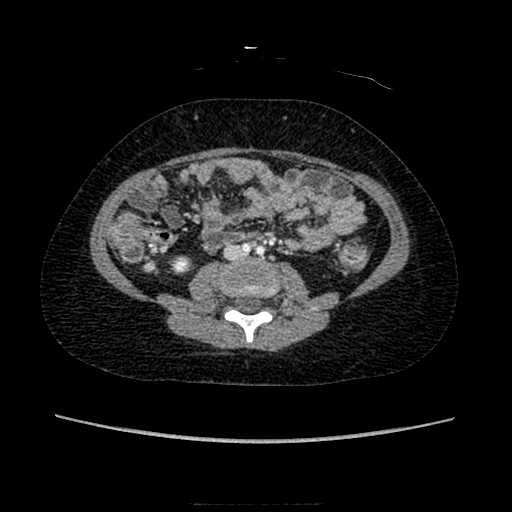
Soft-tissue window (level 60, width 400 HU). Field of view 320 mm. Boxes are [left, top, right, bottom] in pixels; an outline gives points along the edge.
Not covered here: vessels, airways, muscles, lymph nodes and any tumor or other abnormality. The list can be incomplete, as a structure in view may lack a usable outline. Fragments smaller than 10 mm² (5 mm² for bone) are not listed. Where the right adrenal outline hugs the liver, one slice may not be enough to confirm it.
Axial CT image, 7-year-old girl, with intravenous contrast.
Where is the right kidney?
At [173, 256, 189, 272].
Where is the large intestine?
Outline 127,207 132,208 139,214 143,229 144,256 140,261 133,263 126,262 120,253 110,243 107,237 108,228 118,212 122,208; outline 352,237 356,237 363,240 369,250 369,257 367,262 363,268 357,271 348,271 344,269 338,258 338,252 341,246 349,238.
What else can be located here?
- Small intestine: outline 157,173 162,175 168,185 168,191 158,201 157,209 154,212 144,212 131,206 126,200 130,192 139,184; [142, 260, 156, 272]; outline 146,227 156,227 168,230 175,237 167,244 150,243 146,240 145,237 144,230; outline 166,204 174,204 176,206 179,214 185,221 183,225 175,229 171,229 168,226 160,213 161,207; outline 221,157 260,160 279,176 291,168 314,168 336,175 349,182 355,197 365,203 363,213 367,220 352,232 338,236 330,245 308,252 290,249 285,240 298,241 300,237 295,232 296,228 311,224 312,219 290,222 280,212 271,221 251,217 224,228 228,231 257,230 261,237 226,243 211,256 200,240 202,204 215,197 224,203 221,207 223,212 244,209 250,201 242,192 250,186 257,188 260,181 254,177 239,185 234,184 220,167 213,170 205,185 191,173 186,185 179,185 175,180 191,162
- Bones: outline 232,309 244,315 255,315 262,311 266,311 271,315 272,318 267,322 259,324 254,329 252,340 249,342 246,339 246,333 244,329 237,322 230,321 225,318 224,316 226,312
- Skin surface: outline 208,98 292,98 329,106 372,132 412,172 445,225 455,255 458,280 457,299 449,325 424,357 389,375 328,385 214,385 125,379 84,364 58,343 42,312 40,275 46,248 66,207 96,164 135,127 174,106